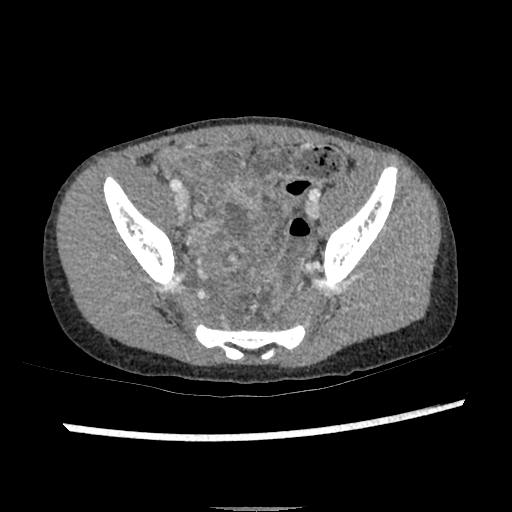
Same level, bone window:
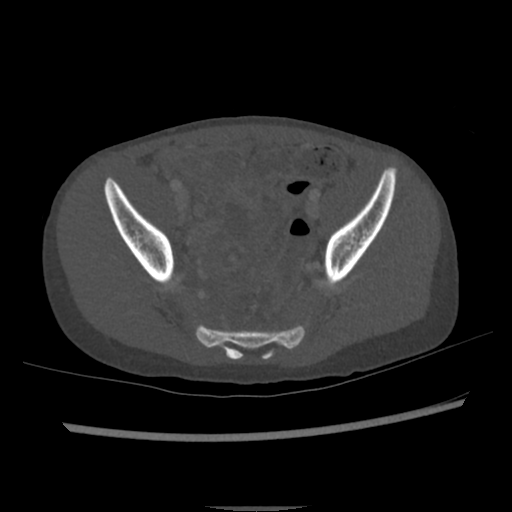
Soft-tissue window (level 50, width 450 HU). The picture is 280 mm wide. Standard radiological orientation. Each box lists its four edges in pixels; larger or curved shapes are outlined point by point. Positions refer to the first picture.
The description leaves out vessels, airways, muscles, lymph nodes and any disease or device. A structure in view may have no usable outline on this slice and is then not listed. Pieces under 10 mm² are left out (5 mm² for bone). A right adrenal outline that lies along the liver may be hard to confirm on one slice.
Transverse CT slice, male, 10 years old, with intravenous contrast.
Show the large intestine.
At left=156, top=146, right=177, bottom=162; left=262, top=260, right=274, bottom=285; outline (289, 179) (309, 179) (317, 182) (319, 185) (309, 189) (290, 212) (284, 213) (282, 211) (281, 206) (281, 187) (282, 184).
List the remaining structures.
- Small intestine: outline (243, 139) (273, 145) (331, 144) (343, 154) (346, 171) (343, 178) (335, 183) (302, 176) (283, 179) (279, 184) (279, 208) (287, 219) (277, 254) (234, 276) (213, 280) (203, 260) (189, 254) (193, 240) (186, 228) (190, 192) (175, 176) (173, 165) (180, 148)
- Rectum: outline (296, 214) (303, 216) (312, 226) (313, 238) (311, 247) (301, 265) (298, 280) (291, 296) (278, 310) (272, 313) (270, 311) (270, 305) (276, 295) (276, 261) (284, 242) (288, 220)
- Bones: outline (108, 177) (120, 186) (132, 205) (160, 229) (170, 241) (174, 268) (164, 284) (154, 280) (141, 266) (117, 231) (103, 190); outline (200, 324) (207, 328) (221, 331) (245, 330) (264, 332) (288, 330) (300, 325) (304, 329) (304, 335) (301, 341) (291, 349) (274, 341) (255, 348) (243, 347) (230, 341) (225, 341) (223, 343) (225, 346) (233, 348) (243, 354) (239, 359) (232, 359) (226, 355) (225, 350) (219, 345) (206, 347) (198, 340) (195, 333) (196, 328); left=262, top=350, right=273, bottom=359; outline (391, 166) (397, 170) (395, 191) (382, 228) (351, 271) (334, 286) (330, 286) (326, 281) (323, 266) (329, 237) (361, 209) (375, 189) (384, 169)
- Skin surface: outline (240, 116) (290, 118) (326, 126) (394, 148) (419, 166) (445, 204) (456, 248) (457, 309) (453, 325) (442, 342) (417, 355) (350, 375) (240, 384) (135, 375) (95, 359) (67, 336) (54, 314) (46, 289) (43, 238) (53, 202) (69, 175) (86, 159) (111, 146) (192, 122)